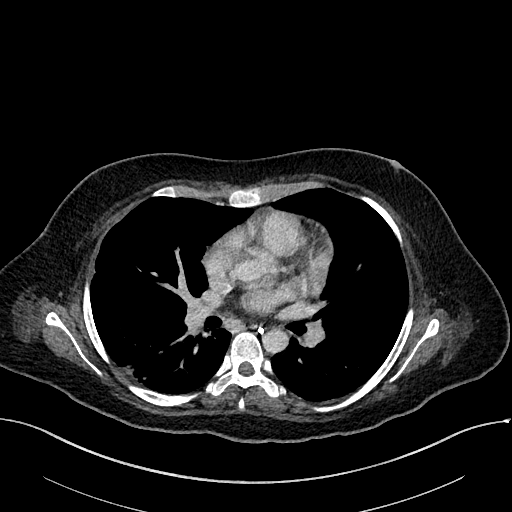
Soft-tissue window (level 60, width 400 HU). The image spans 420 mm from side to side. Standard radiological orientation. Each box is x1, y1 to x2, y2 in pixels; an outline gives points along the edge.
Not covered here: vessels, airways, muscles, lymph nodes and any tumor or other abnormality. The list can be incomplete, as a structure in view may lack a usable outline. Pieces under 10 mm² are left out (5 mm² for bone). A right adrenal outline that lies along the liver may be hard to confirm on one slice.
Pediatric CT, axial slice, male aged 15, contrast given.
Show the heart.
Outline [261, 208, 316, 220, 329, 234, 333, 256, 319, 294, 321, 305, 308, 317, 278, 320, 230, 308, 215, 308, 202, 301, 202, 294, 209, 283, 202, 264, 207, 247]; 77.0 cm².
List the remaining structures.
- Right lung: outline [158, 196, 191, 198, 250, 211, 242, 221, 205, 247, 199, 261, 205, 271, 207, 286, 197, 296, 188, 288, 178, 245, 173, 250, 178, 270, 176, 286, 167, 281, 154, 282, 185, 303, 185, 330, 168, 344, 169, 347, 188, 337, 206, 339, 212, 334, 206, 326, 206, 319, 211, 316, 217, 317, 221, 321, 219, 326, 230, 334, 216, 371, 198, 387, 183, 393, 153, 389, 145, 383, 148, 376, 136, 374, 131, 363, 119, 365, 100, 338, 90, 300, 96, 259, 106, 235, 138, 205] with a hole [151, 271, 156, 271, 160, 276, 158, 278, 153, 276] with a hole [196, 342, 200, 348, 193, 356, 191, 349] with a hole [183, 357, 185, 359, 185, 368, 183, 370, 177, 370, 176, 368]; 127.7 cm²
- Spinal canal: x1=239 y1=362 x2=253 y2=376
- Esophagus: x1=248 y1=323 x2=268 y2=336; 1.5 cm²
- Left lung: outline [318, 188, 330, 188, 364, 202, 391, 229, 405, 264, 407, 307, 393, 345, 373, 373, 351, 391, 315, 401, 287, 387, 274, 372, 272, 359, 283, 355, 292, 339, 305, 349, 316, 347, 326, 338, 322, 319, 315, 316, 330, 302, 321, 296, 334, 258, 334, 243, 326, 226, 317, 219, 275, 205, 287, 196]; x1=288 y1=321 x2=305 y2=334; 111.8 cm²
- Bones: outline [50, 312, 53, 312, 57, 315, 74, 339, 82, 354, 100, 373, 98, 373, 80, 355, 72, 339, 63, 329, 59, 326, 50, 325, 46, 323, 46, 316]; outline [86, 288, 88, 290, 93, 323, 105, 355, 107, 357, 107, 361, 100, 355, 94, 346, 86, 328, 83, 311, 84, 293]; outline [131, 386, 143, 390, 149, 390, 166, 396, 193, 397, 179, 404, 158, 405, 147, 401, 134, 393, 130, 388]; x1=154 y1=188 x2=174 y2=195; outline [243, 332, 253, 335, 259, 343, 263, 358, 259, 367, 260, 372, 270, 380, 268, 382, 270, 385, 273, 383, 277, 386, 279, 392, 280, 388, 282, 388, 285, 391, 284, 392, 279, 392, 276, 396, 271, 396, 257, 384, 242, 387, 235, 383, 229, 384, 217, 395, 207, 391, 206, 389, 210, 384, 215, 384, 218, 381, 217, 385, 220, 387, 231, 378, 230, 374, 221, 379, 223, 375, 232, 369, 231, 366, 221, 374, 217, 375, 217, 373, 222, 366, 225, 357, 231, 355, 234, 339, 238, 334] with a hole [245, 360, 250, 362, 255, 370, 255, 373, 248, 377, 240, 375, 237, 371, 238, 366]; x1=230 y1=191 x2=259 y2=206; x1=239 y1=399 x2=243 y2=407; x1=264 y1=361 x2=271 y2=371; outline [410, 311, 412, 312, 412, 323, 409, 329, 409, 333, 407, 335, 401, 351, 383, 377, 369, 391, 346, 405, 335, 407, 333, 409, 329, 409, 326, 411, 320, 411, 316, 409, 328, 408, 341, 404, 357, 393, 367, 383, 390, 354, 398, 339, 404, 321]; outline [365, 197, 374, 201, 387, 212, 397, 227, 401, 240, 387, 221, 363, 199]; outline [433, 319, 436, 319, 438, 321, 437, 332, 434, 335, 427, 337, 416, 348, 405, 367, 391, 381, 390, 380, 401, 369, 405, 361, 412, 353, 417, 343, 426, 332, 429, 323]
- Skin surface: outline [314, 148, 348, 148, 394, 160, 435, 195, 465, 246, 491, 279, 510, 317, 510, 345, 490, 371, 440, 393, 410, 413, 366, 431, 296, 443, 243, 443, 209, 433, 177, 435, 131, 427, 79, 405, 45, 383, 0, 366, 0, 268, 38, 237, 68, 193, 91, 172, 119, 160, 160, 152, 220, 160, 251, 160]